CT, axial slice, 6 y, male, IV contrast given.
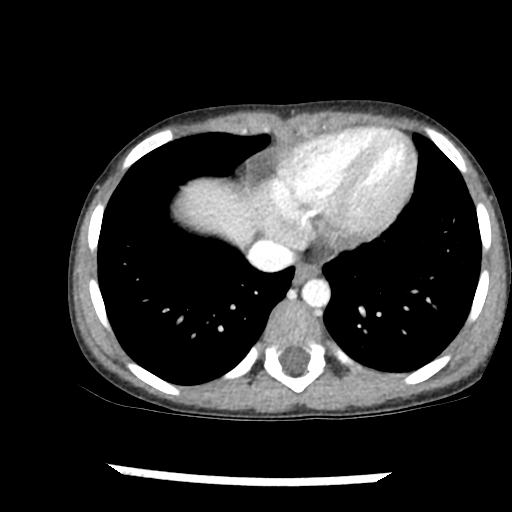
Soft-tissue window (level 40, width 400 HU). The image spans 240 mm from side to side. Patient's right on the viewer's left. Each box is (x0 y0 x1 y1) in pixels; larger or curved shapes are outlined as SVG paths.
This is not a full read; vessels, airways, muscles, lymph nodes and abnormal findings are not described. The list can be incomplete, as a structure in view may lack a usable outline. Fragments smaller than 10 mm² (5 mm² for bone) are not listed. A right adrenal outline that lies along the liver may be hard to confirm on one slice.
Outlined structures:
| Label | Position |
|---|---|
| Right lung | outline M200 134H228L241 138L266 136L268 143L236 163L229 173H200L176 183L165 205L167 227L192 240L217 242L238 254L258 272L274 274L291 268L293 276L285 294L267 314L259 336L230 369L200 383H174L134 360L116 336L98 278V242L108 203L126 173L153 150Z; 61.4 cm² |
| Liver | outline M200 178L228 180L252 187L248 196L249 205L261 235L246 249L243 250L224 235L195 227L174 215L173 205L179 192L192 181Z; 9.1 cm² |
| Heart | outline M361 124L395 128L404 133L413 146L416 162L411 191L398 213L375 235L346 248L334 247L317 238L299 250L267 236L256 221L251 196L259 184L273 175L278 148Z; 34.4 cm² |
| Spinal canal | outline M292 346L300 347L310 355L306 368L299 375H290L286 372L278 358L283 351Z |
| Esophagus | (293 262 318 285) |
| Left lung | outline M416 135L432 143L463 180L477 219L481 244L479 272L469 310L453 338L426 363L406 371H387L351 357L328 330L324 313L332 299V286L323 268L341 254L353 252L363 244L381 238L410 203L420 160V151L414 142Z with a hole M426 295L438 305L437 312L423 300Z with a hole M361 303L368 314L365 320L357 312Z; 47.2 cm² |
| Bones | (88 205 102 249); (89 280 107 326); outline M168 130L171 133L170 139L151 149L129 165L124 166V163L128 155L138 144L156 134Z; outline M130 364L136 365L144 369L174 387L178 392L176 394H170L151 386L141 380L130 369Z; (226 348 257 377); outline M312 343L319 345L323 348V360L325 364L322 368V371L301 391H294L271 375L265 368L264 364L266 360V350L268 348L274 347L276 352L279 353L277 358L281 366V371L286 376L291 378H300L304 376L309 371L307 366L311 357L310 344Z; (338 351 348 361); outline M445 356L449 357L446 363L428 378L412 384L406 382L405 380L408 376L429 363Z; outline M428 130H432L443 136L459 152L464 161V171L461 170L440 149L428 133Z; outline M484 271L487 272L488 275V289L480 312L475 319H472L471 312L474 296L480 278Z; (477 204 491 248) |
| Skin surface | outline M348 99L392 102L427 116L464 146L491 187L510 232V302L491 353L475 381L434 403L397 413L346 419L244 421L179 414L138 399L104 378L88 361L74 334L68 305V266L83 206L116 155L157 123L192 110L233 104Z |